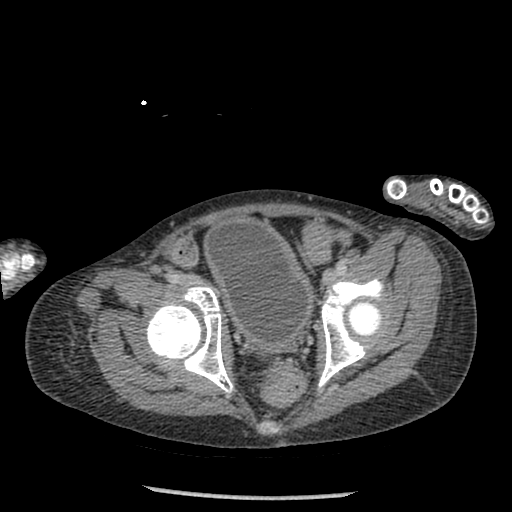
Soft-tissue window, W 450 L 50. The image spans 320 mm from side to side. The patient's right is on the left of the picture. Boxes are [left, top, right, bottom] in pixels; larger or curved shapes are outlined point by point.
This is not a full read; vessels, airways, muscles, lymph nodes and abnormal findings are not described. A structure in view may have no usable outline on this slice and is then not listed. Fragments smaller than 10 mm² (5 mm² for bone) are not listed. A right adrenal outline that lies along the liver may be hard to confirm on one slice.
Pediatric CT, axial slice, male aged 12, with intravenous and oral contrast.
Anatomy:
Right femoral head: outline 164,306 180,306 188,309 199,324 200,336 197,344 190,353 183,357 170,358 160,355 153,350 148,341 149,324 157,311
Large intestine: outline 187,233 194,239 198,248 198,259 195,266 193,267 181,267 176,265 167,257 165,253 166,249 173,240; outline 313,221 349,230 353,235 351,245 348,247 341,247 334,242 330,247 330,257 327,261 322,263 311,263 306,259 303,252 302,232 306,224
Urinary bladder: outline 230,216 256,218 276,229 313,294 314,304 308,320 294,339 280,349 264,347 236,328 204,257 202,243 207,230 218,220
Rectum: outline 275,362 286,362 306,374 308,377 308,384 304,392 295,402 285,408 271,405 265,402 259,395 261,380 269,366
Left femoral head: outline 360,302 369,302 374,304 381,311 382,323 379,328 372,333 359,333 354,330 350,325 349,313 351,309 357,303
Other bones: outline 28,254 33,258 33,263 27,269 21,267 11,277 3,277 2,271 6,269 4,261 10,261 14,258 21,262 22,257; outline 194,287 208,287 216,297 219,310 210,310 207,313 220,315 221,356 223,366 232,385 230,391 222,389 205,376 191,372 185,368 184,361 204,345 207,334 204,312 195,302 184,298 189,289; outline 374,279 381,285 378,296 359,295 342,306 344,327 348,336 363,347 363,356 338,370 320,386 320,378 326,362 325,333 321,312 330,293 334,296 337,295 332,288 333,285 340,281 361,285; outline 396,180 402,181 405,184 406,188 405,193 400,198 397,199 392,197 388,192 389,183; [429, 178, 443, 195]; outline 452,184 460,185 465,190 463,196 464,197 468,195 473,195 476,198 478,202 477,207 481,210 484,210 487,213 485,221 478,222 474,219 473,212 467,210 464,207 463,198 456,203 450,200 448,195 449,187
Outer skin contour: outline 12,238 25,239 38,246 43,253 44,264 40,272 27,284 16,291 5,292 1,290 0,282 0,243 1,240; outline 404,174 436,174 459,180 485,199 493,218 492,226 485,235 459,244 475,297 475,347 467,373 456,392 431,413 394,429 344,441 267,450 218,449 159,439 112,425 56,401 34,381 26,360 25,332 30,312 39,297 62,277 121,248 168,216 216,196 256,189 305,192 387,211 390,205 384,193 385,185 394,176